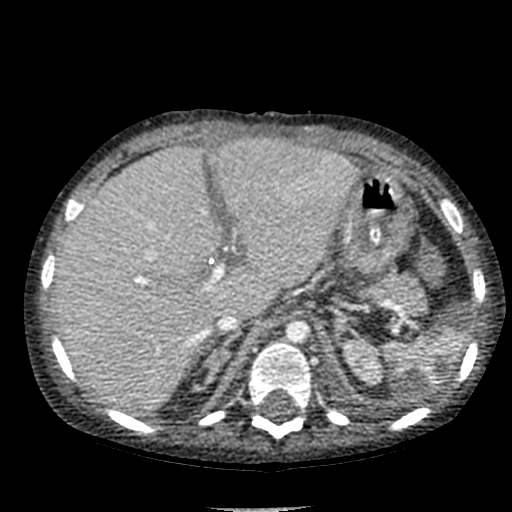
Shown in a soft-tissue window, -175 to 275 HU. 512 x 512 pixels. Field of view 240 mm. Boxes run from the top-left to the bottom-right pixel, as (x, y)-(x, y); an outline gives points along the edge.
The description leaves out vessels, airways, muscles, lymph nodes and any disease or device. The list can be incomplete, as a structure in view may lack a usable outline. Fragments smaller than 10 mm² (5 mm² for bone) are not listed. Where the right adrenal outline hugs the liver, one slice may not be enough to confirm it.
Transverse CT slice, 4 y, male, contrast-enhanced.
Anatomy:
- Liver: outline (244, 138) (268, 138) (326, 148) (357, 168) (332, 218) (321, 261) (305, 279) (283, 287) (259, 313) (250, 316) (229, 314) (217, 319) (175, 388) (157, 407) (134, 412) (106, 405) (87, 388) (78, 374) (60, 324) (57, 305) (59, 271) (74, 228) (102, 187) (134, 162) (175, 146) (208, 149)
- Right adrenal gland: outline (218, 347) (224, 347) (228, 349) (231, 352) (230, 356) (222, 365) (214, 379) (206, 388) (201, 390) (192, 390) (191, 385) (194, 378) (209, 355)
- Spinal canal: (265, 395)-(295, 421)
- Left adrenal gland: (332, 308)-(357, 342)
- Stomach: outline (366, 170) (383, 172) (396, 181) (406, 193) (413, 213) (412, 230) (404, 251) (389, 267) (374, 274) (353, 269) (346, 261) (342, 248) (342, 230) (352, 188) (358, 175)
- Left kidney: (342, 337)-(383, 386)
- Pancreas: outline (399, 272) (410, 273) (416, 278) (423, 288) (428, 303) (428, 308) (425, 314) (421, 316) (412, 315) (392, 298) (377, 300) (370, 297) (364, 297) (360, 294) (365, 288) (379, 278)
- Spleen: outline (459, 300) (470, 302) (471, 321) (465, 348) (452, 375) (429, 397) (413, 402) (395, 400) (388, 388) (382, 345) (389, 341) (407, 342) (429, 327) (446, 305)
- Large intestine: (414, 243)-(447, 290)
- Bones: (42, 256)-(54, 287); (52, 338)-(73, 379); (66, 200)-(83, 219); (109, 410)-(152, 433); (200, 412)-(223, 425); outline (276, 343) (292, 346) (299, 351) (306, 362) (309, 374) (309, 394) (305, 405) (299, 405) (282, 387) (272, 389) (257, 403) (252, 400) (250, 382) (254, 363) (266, 348); outline (256, 416) (264, 418) (276, 425) (281, 425) (285, 422) (294, 420) (296, 418) (299, 418) (302, 423) (299, 429) (290, 431) (280, 437) (275, 437) (267, 430) (257, 427) (252, 423) (253, 419); (328, 411)-(347, 425); (392, 408)-(428, 429); (442, 200)-(461, 232); (459, 343)-(477, 380); (474, 271)-(485, 300)
- Skin surface: outline (204, 108) (335, 114) (367, 120) (414, 142) (460, 188) (481, 220) (495, 251) (506, 306) (487, 363) (468, 397) (449, 420) (413, 439) (366, 453) (293, 463) (238, 464) (183, 459) (121, 445) (76, 429) (53, 410) (32, 371) (23, 320) (26, 273) (42, 222) (73, 174) (111, 137) (158, 114)